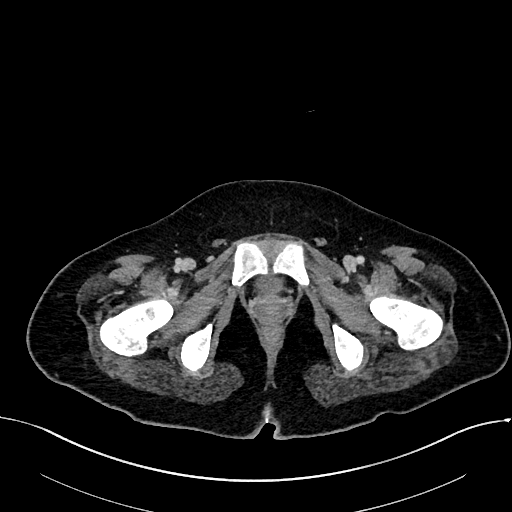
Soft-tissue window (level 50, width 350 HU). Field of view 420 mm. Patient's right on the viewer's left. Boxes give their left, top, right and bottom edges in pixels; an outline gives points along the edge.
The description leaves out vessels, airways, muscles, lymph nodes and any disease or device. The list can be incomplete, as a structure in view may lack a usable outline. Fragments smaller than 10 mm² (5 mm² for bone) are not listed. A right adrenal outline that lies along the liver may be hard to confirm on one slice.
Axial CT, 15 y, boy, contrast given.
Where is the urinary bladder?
At left=254, top=276, right=285, bottom=293.
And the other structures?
- Prostate: left=253, top=294, right=287, bottom=326
- Right proximal femur: outline (160, 299) (166, 300) (171, 304) (173, 314) (166, 324) (146, 337) (147, 350) (144, 353) (127, 357) (108, 349) (102, 343) (99, 331) (101, 325) (108, 318) (138, 304)
- Left proximal femur: outline (379, 296) (406, 300) (433, 310) (443, 321) (441, 334) (431, 344) (419, 349) (407, 350) (400, 347) (396, 332) (379, 321) (370, 310) (370, 302)
- Other bones: left=181, top=325, right=211, bottom=370; left=232, top=244, right=266, bottom=285; outline (290, 244) (299, 246) (301, 248) (303, 265) (309, 281) (307, 284) (300, 283) (290, 275) (280, 271) (275, 271) (274, 269) (274, 265) (278, 256); left=332, top=325, right=363, bottom=369
- Skin surface: outline (239, 180) (291, 180) (320, 186) (452, 246) (473, 263) (493, 291) (510, 326) (510, 358) (496, 373) (406, 413) (386, 413) (352, 429) (316, 437) (281, 439) (265, 427) (250, 439) (241, 441) (191, 429) (139, 423) (53, 381) (38, 368) (26, 342) (28, 323) (50, 281) (69, 262) (113, 238) (156, 222) (215, 186)